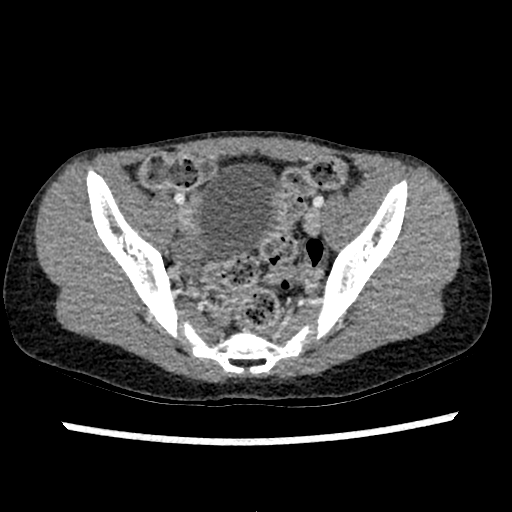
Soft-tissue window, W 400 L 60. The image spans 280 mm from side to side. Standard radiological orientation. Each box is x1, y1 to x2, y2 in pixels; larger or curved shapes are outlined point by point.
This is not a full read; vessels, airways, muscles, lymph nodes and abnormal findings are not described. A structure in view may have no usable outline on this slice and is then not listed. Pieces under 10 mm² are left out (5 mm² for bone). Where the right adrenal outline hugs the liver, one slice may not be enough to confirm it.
Transverse CT slice, female aged 10, IV contrast given.
Outlined structures:
| Structure | Location |
|---|---|
| Large intestine | x1=137 y1=151 x2=201 y2=190; outline [327, 154, 346, 160, 350, 173, 342, 187, 315, 193, 303, 213, 301, 227, 304, 235, 312, 238, 320, 235, 325, 241, 322, 262, 307, 274, 302, 283, 278, 296, 283, 313, 275, 328, 259, 331, 238, 322, 224, 326, 212, 321, 204, 307, 205, 289, 200, 280, 202, 263, 209, 259, 235, 258, 260, 247, 281, 223, 279, 190, 283, 169, 306, 164] |
| Small intestine | x1=172 y1=226 x2=206 y2=279; outline [199, 157, 211, 159, 217, 162, 218, 166, 217, 169, 201, 187, 195, 198, 195, 201, 193, 202, 188, 199, 188, 195, 201, 185, 203, 176, 202, 168, 198, 160] |
| Urinary bladder | outline [235, 163, 262, 164, 277, 175, 279, 224, 250, 251, 221, 257, 208, 253, 199, 243, 195, 206, 210, 178, 221, 168] |
| Skeleton | outline [90, 170, 103, 179, 128, 225, 159, 252, 177, 315, 176, 336, 169, 333, 150, 312, 99, 237, 93, 224, 87, 190, 86, 179]; outline [185, 323, 190, 325, 209, 348, 214, 348, 234, 335, 245, 332, 282, 348, 305, 326, 310, 331, 306, 334, 301, 343, 301, 350, 296, 356, 280, 358, 266, 372, 253, 373, 250, 370, 254, 366, 263, 365, 266, 362, 264, 357, 229, 358, 228, 361, 231, 365, 243, 369, 237, 373, 226, 371, 214, 359, 195, 356, 192, 350, 193, 344, 184, 333]; outline [404, 180, 407, 195, 397, 239, 357, 297, 318, 338, 317, 321, 325, 303, 325, 286, 338, 254, 369, 224, 392, 187] |
| Outer skin contour | outline [228, 130, 289, 132, 358, 148, 400, 152, 418, 158, 436, 170, 468, 211, 487, 261, 491, 305, 485, 327, 476, 342, 443, 363, 368, 391, 339, 398, 284, 401, 160, 399, 53, 367, 24, 352, 14, 337, 1, 298, 1, 276, 20, 222, 47, 179, 69, 158, 89, 149, 132, 146] |